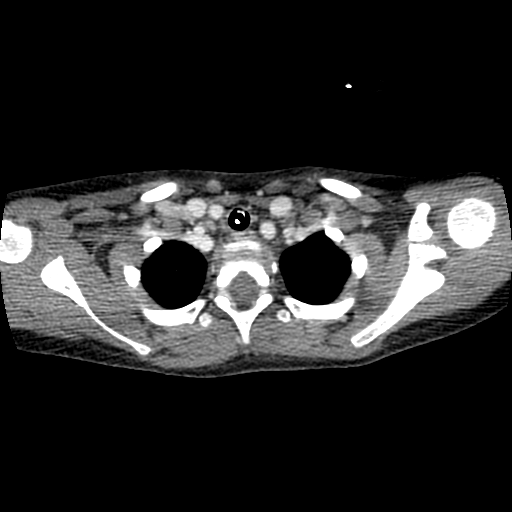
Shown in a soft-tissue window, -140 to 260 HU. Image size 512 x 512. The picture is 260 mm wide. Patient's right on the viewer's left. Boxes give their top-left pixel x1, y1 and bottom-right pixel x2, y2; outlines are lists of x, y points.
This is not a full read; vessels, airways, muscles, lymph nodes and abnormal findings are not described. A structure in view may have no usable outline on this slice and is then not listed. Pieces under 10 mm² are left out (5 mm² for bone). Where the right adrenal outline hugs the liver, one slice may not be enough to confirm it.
CT, axial slice, 5-year-old girl, with intravenous contrast.
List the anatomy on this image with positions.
Right lung: outline [169, 242, 181, 242, 190, 246, 200, 254, 205, 262, 205, 272, 199, 291, 189, 302, 176, 307, 168, 307, 159, 302, 147, 289, 142, 278, 145, 263, 159, 248]
Spinal canal: outline [240, 276, 247, 276, 250, 278, 255, 283, 257, 288, 255, 299, 248, 305, 237, 304, 230, 295, 229, 290, 232, 282]
Esophagus: x1=236 y1=231 x2=254 y2=239
Left lung: outline [316, 234, 326, 237, 347, 257, 349, 262, 349, 271, 337, 294, 329, 301, 322, 303, 310, 303, 294, 296, 286, 285, 280, 267, 280, 259, 286, 250]
Bones: outline [4, 220, 10, 221, 16, 226, 27, 228, 31, 234, 31, 247, 29, 253, 21, 261, 16, 263, 10, 263, 1, 260, 0, 246, 3, 237, 2, 228]; outline [59, 256, 63, 258, 63, 264, 65, 268, 74, 281, 78, 283, 76, 285, 92, 313, 114, 332, 129, 340, 148, 347, 150, 350, 147, 353, 140, 353, 132, 345, 113, 335, 69, 296, 49, 288, 43, 282, 40, 277, 42, 269]; x1=124 y1=265 x2=139 y2=288; outline [167, 182, 174, 184, 175, 191, 161, 200, 150, 202, 142, 201, 141, 197, 145, 192]; x1=143 y1=236 x2=161 y2=252; outline [197, 300, 202, 300, 203, 305, 191, 323, 184, 323, 176, 326, 166, 326, 157, 324, 151, 321, 144, 311, 145, 308, 149, 310, 178, 309]; x1=200 y1=314 x2=211 y2=326; outline [241, 260, 253, 261, 259, 264, 266, 273, 269, 283, 266, 286, 259, 285, 246, 271, 240, 270, 230, 280, 223, 291, 223, 293, 227, 294, 226, 296, 230, 298, 230, 307, 238, 313, 243, 313, 251, 310, 255, 306, 262, 290, 265, 290, 265, 292, 271, 296, 271, 301, 253, 319, 248, 332, 247, 343, 242, 339, 242, 334, 233, 318, 219, 307, 214, 299, 221, 292, 219, 286, 216, 284, 219, 271, 227, 264, 227, 262]; x1=232 y1=240 x2=259 y2=249; outline [289, 297, 314, 306, 337, 303, 345, 298, 351, 298, 353, 302, 343, 313, 342, 316, 337, 319, 322, 320, 314, 318, 297, 318, 290, 311, 288, 313, 289, 320, 283, 321, 278, 318, 278, 310, 282, 308, 286, 310, 289, 309, 285, 301]; outline [324, 179, 336, 179, 349, 184, 358, 189, 359, 195, 354, 198, 348, 198, 333, 192, 323, 185, 322, 180]; x1=325 y1=227 x2=344 y2=242; outline [422, 202, 429, 205, 426, 223, 433, 232, 427, 240, 422, 242, 426, 245, 433, 244, 445, 252, 444, 257, 431, 259, 423, 266, 425, 269, 439, 272, 444, 278, 443, 283, 418, 301, 385, 331, 367, 343, 356, 346, 351, 341, 352, 337, 383, 314, 397, 295, 409, 265, 408, 230, 416, 208]; x1=352 y1=254 x2=367 y2=277; outline [468, 198, 475, 198, 489, 203, 495, 213, 494, 228, 491, 231, 492, 235, 480, 246, 474, 248, 462, 247, 456, 243, 449, 235, 447, 224, 448, 214, 451, 209]
Skin surface: outline [292, 166, 327, 166, 407, 176, 456, 172, 481, 172, 491, 176, 499, 184, 510, 207, 510, 299, 490, 317, 456, 333, 371, 363, 335, 369, 181, 377, 34, 353, 16, 340, 1, 304, 0, 277, 1, 208, 16, 192, 92, 176, 142, 170, 189, 168, 250, 173]